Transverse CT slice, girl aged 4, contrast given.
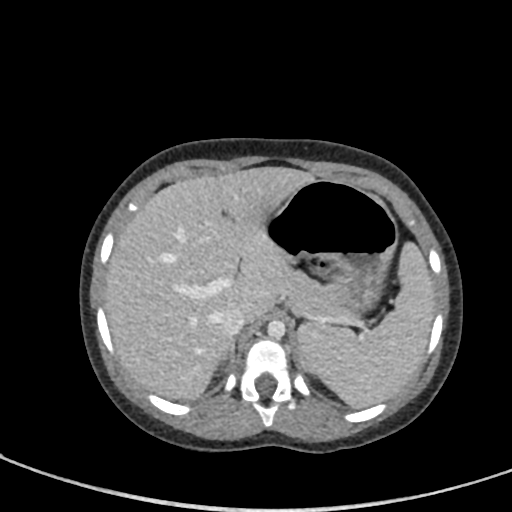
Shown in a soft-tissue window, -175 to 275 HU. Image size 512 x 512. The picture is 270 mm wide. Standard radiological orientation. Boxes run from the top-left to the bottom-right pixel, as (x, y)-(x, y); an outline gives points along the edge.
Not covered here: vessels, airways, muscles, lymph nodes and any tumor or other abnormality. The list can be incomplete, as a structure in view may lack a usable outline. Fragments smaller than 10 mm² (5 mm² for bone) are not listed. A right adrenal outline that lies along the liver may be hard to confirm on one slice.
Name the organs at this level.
Spinal canal, liver, spleen, stomach, pancreas, small intestine, right adrenal gland and left adrenal gland.
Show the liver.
Outline (261, 167) (292, 168) (311, 175) (282, 200) (263, 228) (263, 235) (287, 263) (277, 299) (263, 316) (252, 322) (234, 308) (227, 309) (220, 316) (219, 327) (227, 343) (226, 349) (196, 398) (176, 401) (157, 395) (129, 373) (111, 336) (106, 286) (116, 242) (140, 209) (168, 186).
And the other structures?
- Spinal canal: outline (264, 374) (273, 377) (276, 382) (274, 391) (268, 396) (261, 395) (257, 390) (255, 383) (255, 380) (259, 376)
- Spleen: outline (408, 240) (421, 254) (433, 289) (433, 313) (425, 348) (417, 369) (398, 394) (374, 405) (355, 408) (343, 401) (321, 379) (319, 372) (353, 349) (395, 311) (395, 300) (400, 293) (400, 255)
- Stomach: outline (315, 179) (332, 180) (367, 190) (381, 199) (393, 216) (397, 232) (394, 258) (385, 287) (369, 313) (355, 313) (348, 296) (335, 286) (333, 278) (338, 264) (334, 260) (308, 255) (291, 262) (265, 233) (271, 216) (283, 202)
- Pancreas: outline (291, 273) (304, 274) (324, 285) (337, 289) (349, 301) (351, 309) (340, 317) (323, 317) (294, 313) (286, 305) (283, 292) (288, 275); outline (304, 323) (320, 324) (351, 330) (355, 334) (356, 342) (352, 347) (322, 367) (311, 372) (308, 369) (297, 343) (296, 331)
- Small intestine: outline (313, 256) (329, 260) (335, 264) (335, 268) (328, 280) (318, 278) (311, 274) (309, 271) (306, 261) (308, 258)
- Right adrenal gland: (230, 340)-(234, 362)
- Left adrenal gland: (301, 361)-(307, 372)
- Bones: (98, 309)-(112, 351); (101, 234)-(113, 262); outline (151, 395) (171, 402) (173, 404) (185, 406) (189, 409) (187, 412) (183, 414) (172, 414) (165, 412) (152, 403) (149, 397); (226, 375)-(235, 389); outline (265, 340) (276, 343) (283, 350) (285, 370) (290, 385) (290, 398) (283, 401) (276, 401) (273, 395) (278, 384) (277, 379) (269, 371) (263, 371) (254, 379) (254, 387) (258, 394) (258, 398) (254, 402) (265, 409) (277, 406) (270, 425) (264, 423) (262, 416) (254, 406) (255, 403) (244, 399) (241, 389) (242, 377) (247, 368) (248, 354) (255, 344); (294, 375)-(308, 394); outline (380, 404) (384, 406) (383, 409) (377, 415) (367, 420) (349, 421) (345, 417) (349, 414) (360, 412); (429, 250)-(440, 272); (429, 315)-(442, 351)
- Skin surface: outline (236, 137) (324, 140) (380, 156) (414, 182) (447, 232) (457, 258) (462, 285) (459, 346) (451, 369) (434, 398) (401, 429) (370, 443) (327, 454) (310, 454) (280, 447) (226, 453) (194, 451) (171, 445) (137, 426) (115, 405) (99, 382) (86, 351) (79, 303) (82, 257) (96, 218) (124, 179) (155, 154) (186, 142)